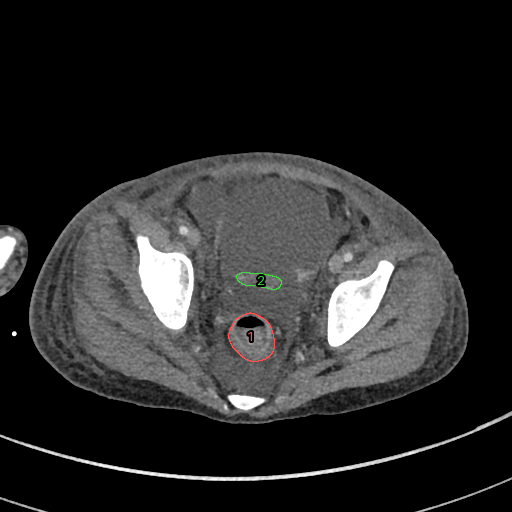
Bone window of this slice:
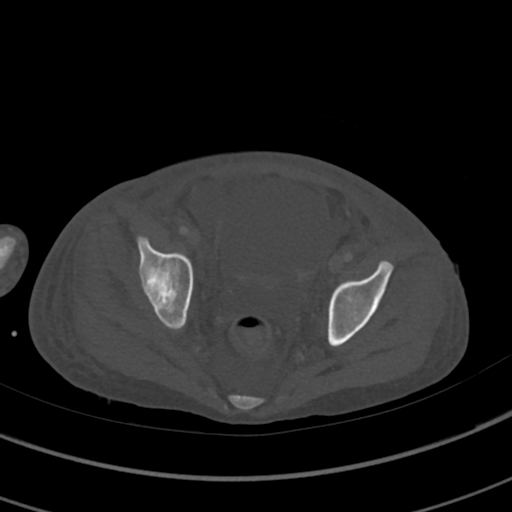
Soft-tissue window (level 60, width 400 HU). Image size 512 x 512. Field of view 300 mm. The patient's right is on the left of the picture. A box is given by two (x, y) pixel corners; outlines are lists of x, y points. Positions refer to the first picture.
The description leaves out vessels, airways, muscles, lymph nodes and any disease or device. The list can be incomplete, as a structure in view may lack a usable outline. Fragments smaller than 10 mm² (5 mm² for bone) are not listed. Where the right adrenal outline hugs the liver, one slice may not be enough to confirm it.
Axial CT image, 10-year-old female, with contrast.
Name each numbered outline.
1: rectum
2: uterus with cervix
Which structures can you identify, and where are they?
- Rectum: (228, 312)-(274, 361)
- Uterus with cervix: (236, 272)-(281, 289)
- Bone: (0, 236)-(15, 267); outline (138, 236) (146, 237) (150, 245) (158, 251) (182, 253) (191, 263) (193, 288) (186, 320) (180, 328) (174, 329) (165, 325) (156, 315) (144, 292) (139, 274); (224, 405)-(227, 409); (229, 395)-(263, 409); outline (382, 260) (389, 262) (393, 269) (376, 310) (365, 325) (349, 339) (338, 346) (330, 345) (327, 338) (327, 326) (328, 306) (332, 293) (342, 282) (360, 280) (371, 275)
- Body surface (skin): (0, 224)-(28, 294); outline (234, 152) (282, 152) (333, 164) (391, 196) (429, 230) (457, 270) (468, 312) (465, 349) (444, 377) (394, 401) (350, 413) (271, 423) (231, 424) (187, 411) (146, 407) (103, 397) (67, 380) (42, 356) (29, 328) (32, 287) (40, 265) (71, 219) (94, 198) (118, 184) (186, 160)